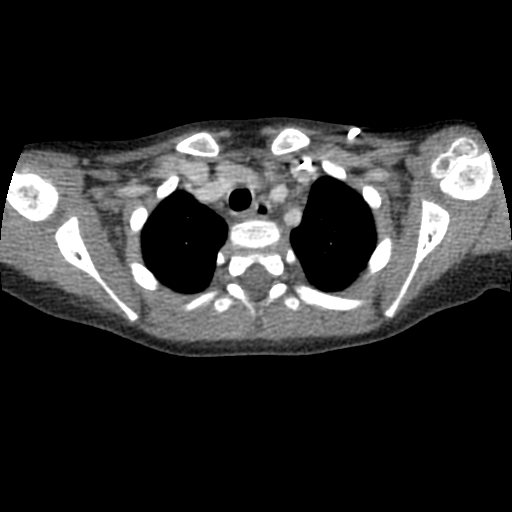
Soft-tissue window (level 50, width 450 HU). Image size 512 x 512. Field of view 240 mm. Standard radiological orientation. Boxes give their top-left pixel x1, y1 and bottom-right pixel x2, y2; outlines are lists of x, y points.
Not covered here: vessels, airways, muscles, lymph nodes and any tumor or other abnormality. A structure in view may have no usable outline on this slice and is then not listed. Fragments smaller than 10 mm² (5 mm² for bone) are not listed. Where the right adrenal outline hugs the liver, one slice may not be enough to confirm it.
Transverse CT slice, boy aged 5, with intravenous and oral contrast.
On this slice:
- Right lung: outline [176, 192, 188, 194, 217, 215, 226, 226, 225, 238, 216, 252, 211, 276, 207, 284, 196, 291, 181, 291, 168, 285, 154, 273, 144, 257, 144, 228, 156, 209]
- Vertebral canal: x1=243 y1=265 x2=270 y2=295
- Esophagus: x1=249 y1=196 x2=273 y2=219
- Left lung: outline [322, 176, 339, 180, 360, 195, 370, 209, 376, 234, 375, 246, 364, 268, 351, 283, 335, 291, 320, 289, 309, 281, 290, 241, 292, 230, 302, 219, 310, 189]
- Bone: x1=7 y1=173 x2=58 y2=221; outline [72, 217, 77, 219, 80, 237, 99, 277, 113, 294, 137, 316, 135, 319, 130, 319, 106, 289, 93, 276, 70, 263, 62, 255, 55, 235, 58, 229]; x1=130 y1=207 x2=147 y2=231; x1=131 y1=263 x2=156 y2=290; x1=157 y1=175 x2=178 y2=197; x1=176 y1=132 x2=218 y2=156; x1=186 y1=293 x2=214 y2=309; x1=214 y1=298 x2=231 y2=311; x1=218 y1=255 x2=223 y2=263; x1=227 y1=284 x2=249 y2=305; x1=229 y1=254 x2=283 y2=276; x1=231 y1=221 x2=279 y2=247; x1=269 y1=283 x2=285 y2=300; x1=272 y1=128 x2=309 y2=154; x1=285 y1=298 x2=298 y2=309; x1=286 y1=253 x2=293 y2=262; outline [303, 286, 320, 292, 322, 294, 339, 297, 343, 299, 344, 298, 350, 300, 358, 300, 360, 303, 355, 307, 349, 309, 330, 309, 322, 307, 320, 305, 307, 303, 301, 298, 300, 294, 297, 291, 300, 287]; x1=322 y1=160 x2=345 y2=178; x1=362 y1=186 x2=380 y2=207; x1=370 y1=238 x2=391 y2=273; outline [424, 200, 438, 205, 447, 212, 449, 216, 447, 229, 441, 240, 418, 263, 396, 308, 389, 316, 386, 314, 386, 311, 400, 294, 414, 264, 421, 225, 422, 202]; outline [461, 137, 472, 141, 477, 148, 478, 156, 485, 152, 487, 153, 491, 163, 493, 176, 491, 183, 488, 190, 477, 199, 460, 199, 443, 191, 440, 187, 440, 182, 443, 179, 436, 177, 431, 171, 434, 161, 441, 154, 447, 152, 452, 144]
- Body surface (skin): outline [262, 117, 295, 117, 376, 127, 411, 126, 441, 120, 461, 120, 470, 124, 491, 156, 510, 207, 510, 287, 490, 291, 371, 343, 306, 355, 217, 357, 181, 356, 158, 351, 95, 327, 49, 315, 1, 289, 0, 229, 4, 211, 1, 207, 17, 164, 30, 146, 60, 140, 128, 139, 198, 121]